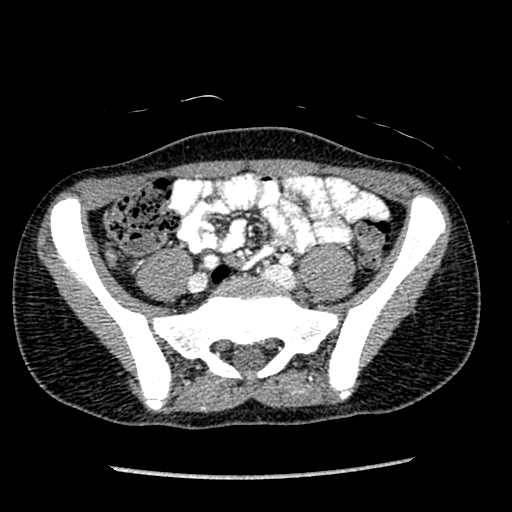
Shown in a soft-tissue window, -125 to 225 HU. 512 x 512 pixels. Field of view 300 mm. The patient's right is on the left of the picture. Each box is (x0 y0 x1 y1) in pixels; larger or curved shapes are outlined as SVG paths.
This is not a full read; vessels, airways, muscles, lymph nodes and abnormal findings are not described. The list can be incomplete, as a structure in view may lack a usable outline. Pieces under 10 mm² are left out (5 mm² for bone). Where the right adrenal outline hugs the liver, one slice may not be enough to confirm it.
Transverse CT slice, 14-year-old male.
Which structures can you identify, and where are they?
- Small intestine: (119 232 169 257); outline M249 171L279 180L289 176L343 178L382 200L389 219L363 215L348 225L353 237L348 244H318L299 256L283 243L255 265L241 271L240 266L270 240L272 228L258 208L235 209L227 215L207 217L218 238L227 234L235 218L246 217L245 244L228 253L204 249L192 254L188 245L174 235L183 223L181 213L168 206L174 180L215 182Z
- Large intestine: outline M158 177H165L171 182V194L165 209L179 215L181 219L179 227L171 232L134 230L119 242L112 240L106 233L104 226L108 209L119 198Z; (210 264 232 285); (355 218 392 274)
- Skeleton: outline M66 199H75L79 204L80 223L88 254L103 286L122 307L139 313L146 319L152 337L165 359L170 375L169 386L157 409L146 403L147 398L142 391L132 353L120 326L62 258L56 247L51 230L52 210L56 204Z; outline M276 296L286 297L307 310L333 314L337 323L313 351L295 353L280 370L264 377H259L258 372L285 345L278 337L251 343H238L227 338L213 341L208 350L239 374V377H224L214 373L200 357L182 355L154 329L155 318L188 314L210 300Z; outline M417 197L428 198L436 205L445 226L424 257L396 286L376 316L361 349L353 384L344 390L349 394L342 398L340 394L343 391L332 386L329 375L330 360L341 328L349 310L366 300L390 274L406 237L412 202Z
- Outer skin contour: outline M254 126L296 128L372 156L404 162L425 171L448 190L469 229L480 283L477 336L463 366L436 391L397 411L307 425H248L202 430L119 425L83 413L50 396L24 363L12 313V279L18 244L32 212L44 195L59 181L80 170L122 162L193 134Z